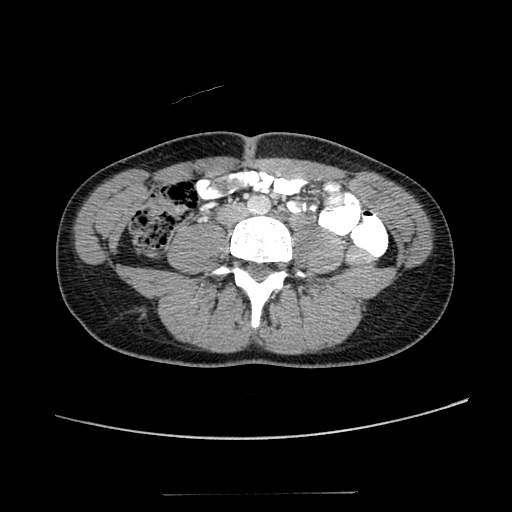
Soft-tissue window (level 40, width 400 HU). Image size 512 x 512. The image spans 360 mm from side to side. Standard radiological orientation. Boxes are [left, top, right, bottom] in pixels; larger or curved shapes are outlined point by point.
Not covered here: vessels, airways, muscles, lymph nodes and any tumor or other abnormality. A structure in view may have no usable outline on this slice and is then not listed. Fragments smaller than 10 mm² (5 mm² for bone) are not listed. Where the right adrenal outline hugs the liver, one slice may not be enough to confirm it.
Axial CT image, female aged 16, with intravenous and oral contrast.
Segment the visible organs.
[{"structure": "small intestine", "location": ["[198, 169, 309, 199]", "outline 327,181 338,182 345,192 358,198 379,219 387,235 386,248 381,255 352,240 349,233 340,235 322,226 318,223 317,216 311,212 296,212 287,209 286,202 289,200 312,203 320,207 325,201 323,184"]},
{"structure": "large intestine", "location": ["outline 191,178 196,182 200,200 191,218 174,232 161,255 152,257 136,251 128,228 128,218 132,212 156,185", "[345, 244, 376, 264]"]},
{"structure": "bones", "location": ["[216, 268, 227, 273]", "[229, 215, 292, 262]", "outline 236,268 244,271 258,283 261,283 268,276 274,273 283,272 285,274 282,286 280,288 275,288 272,290 264,302 261,308 259,324 256,327 252,326 251,324 252,306 248,293 235,281 234,270"]},
{"structure": "skin surface", "location": ["outline 203,132 245,135 293,132 316,136 378,160 423,187 445,218 455,264 449,300 433,327 414,344 394,355 337,367 287,367 264,363 192,367 127,355 94,338 67,307 56,273 58,228 70,198 89,177 118,160 175,138"]}]